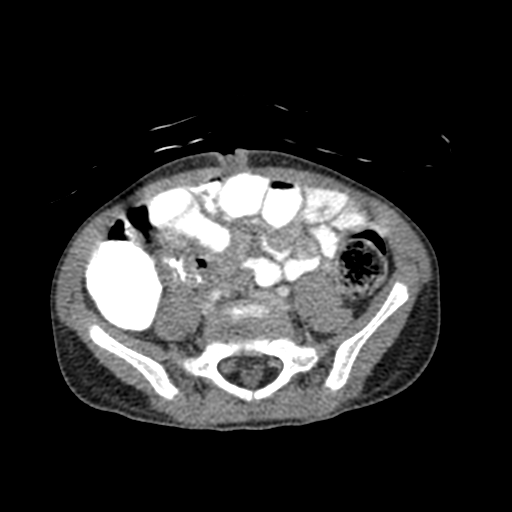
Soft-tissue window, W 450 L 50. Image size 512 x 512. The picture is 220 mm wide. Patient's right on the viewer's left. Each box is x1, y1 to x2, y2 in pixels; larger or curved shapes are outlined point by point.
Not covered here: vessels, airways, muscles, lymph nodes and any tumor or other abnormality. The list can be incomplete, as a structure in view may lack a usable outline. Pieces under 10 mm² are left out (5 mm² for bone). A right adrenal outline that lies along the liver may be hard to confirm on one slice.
Transverse CT slice, 2 y, male, with intravenous and oral contrast.
On this slice:
Small intestine: outline [238, 173, 343, 192, 365, 206, 386, 234, 370, 225, 350, 231, 340, 240, 334, 258, 327, 265, 290, 284, 280, 283, 267, 288, 254, 285, 239, 293, 218, 287, 215, 284, 218, 254, 192, 237, 155, 226, 151, 207, 154, 198, 166, 189, 212, 182, 223, 184]
Large intestine: outline [143, 203, 149, 207, 148, 220, 153, 227, 202, 245, 215, 256, 216, 267, 214, 279, 207, 287, 166, 285, 149, 326, 140, 331, 129, 331, 114, 325, 100, 312, 87, 291, 86, 273, 109, 223, 127, 208]; x1=210 y1=176 x2=222 y2=181; outline [365, 228, 373, 229, 383, 236, 388, 249, 389, 271, 384, 282, 371, 296, 362, 300, 351, 300, 344, 297, 340, 291, 336, 278, 336, 260, 343, 242, 353, 233]
Bones: outline [93, 325, 98, 326, 110, 337, 127, 348, 148, 357, 159, 364, 165, 372, 169, 382, 177, 390, 177, 392, 170, 399, 158, 393, 136, 367, 124, 358, 101, 347, 91, 338, 90, 328]; outline [281, 338, 287, 339, 300, 348, 312, 348, 317, 359, 308, 369, 297, 371, 276, 390, 258, 399, 253, 396, 248, 400, 231, 393, 220, 387, 212, 379, 194, 374, 184, 365, 186, 361, 198, 358, 207, 346, 214, 342, 245, 344, 255, 340, 271, 342] with a hole [242, 346, 246, 349, 276, 355, 283, 362, 283, 369, 278, 377, 271, 384, 253, 393, 230, 384, 216, 369, 216, 364, 220, 359]; x1=232 y1=306 x2=264 y2=315; outline [397, 282, 405, 286, 407, 299, 387, 316, 369, 335, 359, 348, 345, 382, 339, 388, 333, 390, 326, 385, 326, 380, 333, 368, 338, 348, 347, 339, 361, 331, 372, 320, 381, 309]
Skin surface: outline [239, 149, 284, 151, 329, 166, 389, 200, 417, 225, 433, 250, 439, 275, 439, 334, 427, 365, 410, 385, 382, 401, 312, 423, 267, 429, 172, 427, 131, 419, 86, 403, 73, 392, 62, 374, 51, 323, 52, 281, 70, 239, 94, 212, 158, 166, 190, 153]